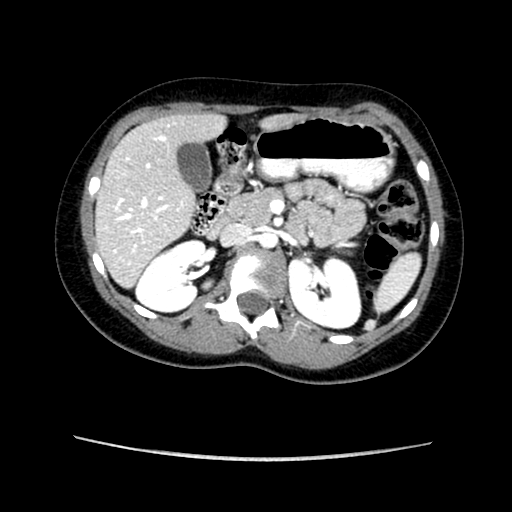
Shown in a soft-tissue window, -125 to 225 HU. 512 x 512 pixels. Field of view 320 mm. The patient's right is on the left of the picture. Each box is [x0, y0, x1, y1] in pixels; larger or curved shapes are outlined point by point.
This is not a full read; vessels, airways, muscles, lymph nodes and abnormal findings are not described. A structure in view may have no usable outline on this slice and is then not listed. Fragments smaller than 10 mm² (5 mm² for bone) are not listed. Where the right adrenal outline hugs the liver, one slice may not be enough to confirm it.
Axial CT image, girl, 10 years old, with intravenous and oral contrast.
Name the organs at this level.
Spinal canal, liver, gallbladder, spleen, stomach, pancreas, duodenum, small intestine, large intestine, right kidney and left kidney.
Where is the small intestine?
Outline 306,178 319,178 337,187 346,198 362,201 366,216 363,228 352,237 318,247 314,243 311,225 300,216 290,213 296,204 291,201 283,187 285,184 300,182.
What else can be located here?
Spinal canal: outline 245,293 257,293 262,295 266,299 266,307 262,311 255,314 251,314 244,311 239,305 239,298 241,295
Liver: outline 208,114 224,117 223,129 211,138 181,140 173,150 175,171 194,197 189,224 147,261 130,288 122,287 104,264 95,227 98,193 110,156 127,133 146,122 169,115; outline 283,113 297,113 306,115 295,121 270,128 264,128 259,124 259,121 262,118
Gallbladder: outline 186,141 201,142 207,151 210,163 210,180 208,186 202,191 196,191 190,188 184,183 178,174 175,162 175,153 177,147
Spleen: outline 409,252 416,252 421,259 420,268 415,279 406,293 394,305 384,311 376,310 374,308 376,294 383,279 394,262 400,256
Stomach: outline 308,118 363,123 382,130 394,151 393,166 387,178 374,189 353,191 336,178 324,174 302,174 277,182 260,175 254,150 258,136
Pancreas: outline 269,187 278,188 283,194 283,199 273,198 269,201 268,204 271,210 271,217 267,223 259,226 248,226 240,223 229,215 227,206 233,197 244,193 258,192
Duodenum: outline 222,214 227,215 230,218 230,220 222,226 216,238 209,240 206,237 206,233; outline 289,216 298,217 302,221 304,232 308,238 307,242 304,245 285,229 285,224
Large intestine: outline 232,126 243,128 247,133 248,163 244,171 246,186 230,195 222,211 205,233 197,235 192,231 196,205 200,196 210,189 218,173 216,142 223,132; outline 399,179 406,180 417,195 417,215 424,222 423,235 416,247 402,250 372,286 364,262 363,247 368,237 377,230 377,223 382,219 378,207 384,193 393,182
Right kidney: outline 192,240 200,241 204,245 202,256 189,269 190,280 197,292 193,300 185,307 169,312 152,309 140,302 136,297 135,289 147,266 162,252 182,242; [201, 280, 213, 289]
Left kidney: outline 330,258 346,263 353,272 357,284 360,313 354,323 344,328 323,326 307,318 296,308 290,294 288,269 292,260 301,260 322,270 324,262
Skeleton: [88, 177, 100, 194]; [92, 253, 104, 273]; [134, 305, 155, 318]; outline 247,255 255,256 260,261 260,264 249,274 260,287 249,289 236,296 239,313 252,324 256,318 272,308 278,324 276,327 262,326 255,332 256,336 254,338 237,322 223,320 216,308 205,306 208,302 212,304 221,304 229,297 231,292 230,280 234,265 242,256; [330, 335, 352, 344]; [399, 299, 416, 317]; [417, 161, 429, 180]; [430, 222, 438, 245]
Outer skin contour: outline 198,76 264,82 366,84 395,95 418,115 435,143 457,194 463,223 463,261 459,286 447,318 436,335 411,360 375,377 327,385 297,382 246,366 211,369 175,367 140,357 116,345 97,330 74,304 60,278 54,251 58,202 74,160 94,131 127,100 157,84